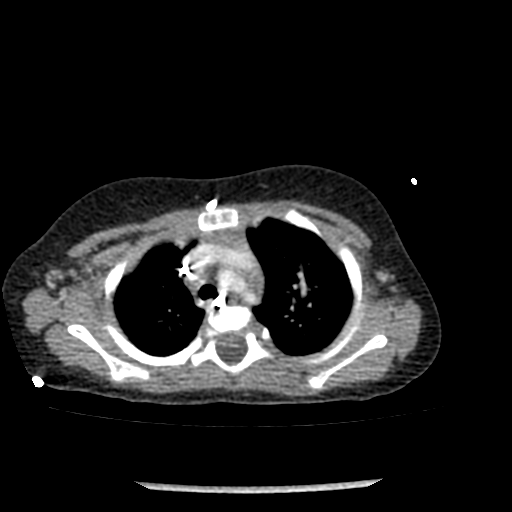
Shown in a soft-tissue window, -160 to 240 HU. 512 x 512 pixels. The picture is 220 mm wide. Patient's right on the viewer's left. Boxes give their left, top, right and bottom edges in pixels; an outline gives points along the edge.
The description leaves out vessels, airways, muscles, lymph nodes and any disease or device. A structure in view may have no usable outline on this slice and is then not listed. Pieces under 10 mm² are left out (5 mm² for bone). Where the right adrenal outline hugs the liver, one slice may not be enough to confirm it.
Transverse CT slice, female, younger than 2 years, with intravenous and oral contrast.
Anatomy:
[{"structure": "right lung", "location": ["outline (167, 245) (180, 252) (177, 264) (169, 268) (176, 272) (193, 304) (202, 311) (202, 316) (195, 334) (185, 346) (173, 353) (154, 355) (140, 348) (125, 331) (116, 313) (115, 299) (122, 281) (136, 271) (147, 254)"]},
{"structure": "esophagus", "location": ["left=210, top=290, right=232, bottom=311"]},
{"structure": "spinal canal", "location": ["left=215, top=331, right=248, bottom=364"]},
{"structure": "left lung", "location": ["outline (268, 218) (316, 235) (342, 264) (347, 275) (352, 296) (349, 312) (333, 339) (316, 351) (286, 353) (254, 313) (264, 297) (265, 274) (250, 241) (250, 231)"]},
{"structure": "bones", "location": ["outline (73, 324) (83, 326) (101, 348) (110, 356) (122, 362) (126, 362) (128, 364) (140, 368) (142, 370) (145, 370) (148, 373) (148, 377) (144, 379) (137, 376) (126, 376) (120, 380) (114, 379) (110, 373) (110, 367) (105, 359) (96, 350) (78, 337) (72, 335) (68, 331) (68, 327)", "left=105, top=262, right=125, bottom=294", "outline (107, 326) (114, 328) (139, 351) (157, 358) (166, 358) (177, 354) (199, 338) (201, 344) (194, 352) (195, 354) (202, 352) (208, 343) (213, 341) (215, 352) (220, 360) (227, 366) (235, 366) (244, 358) (248, 351) (246, 335) (249, 333) (254, 335) (259, 346) (268, 355) (254, 360) (246, 367) (235, 372) (224, 369) (210, 358) (194, 365) (190, 356) (183, 363) (176, 365) (152, 365) (141, 362) (124, 352) (110, 334)", "left=198, top=209, right=237, bottom=231", "left=208, top=305, right=250, bottom=335", "left=286, top=210, right=318, bottom=233", "outline (379, 334) (383, 335) (386, 338) (386, 342) (382, 347) (369, 349) (358, 355) (350, 362) (331, 373) (320, 387) (313, 387) (310, 384) (309, 381) (313, 377) (317, 377) (321, 373) (327, 371) (347, 358) (349, 358) (362, 348) (374, 336)", "outline (355, 326) (356, 329) (352, 332) (349, 339) (336, 353) (324, 359) (320, 363) (316, 363) (313, 361) (317, 358) (320, 358) (333, 349) (348, 335) (351, 329)", "outline (343, 248) (347, 249) (350, 252) (358, 266) (360, 273) (361, 305) (357, 307) (356, 300) (358, 296) (352, 285) (346, 266) (340, 254) (340, 251)"]},
{"structure": "skin surface", "location": ["outline (288, 164) (320, 166) (355, 179) (374, 194) (389, 215) (432, 296) (439, 317) (440, 338) (436, 354) (415, 379) (390, 393) (359, 401) (160, 405) (54, 389) (39, 383) (31, 375) (1, 303) (1, 279) (16, 258) (73, 203) (100, 186) (126, 178) (211, 178)"]}]